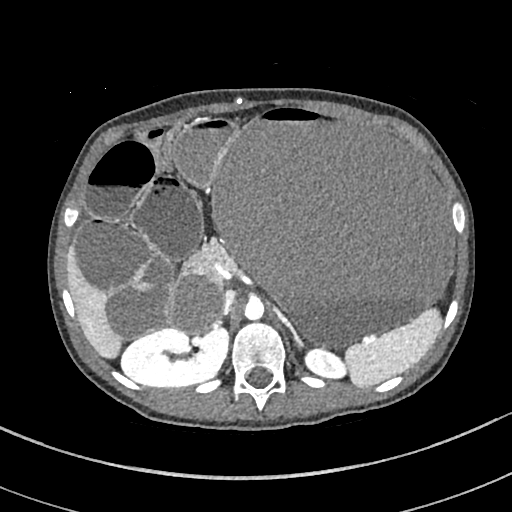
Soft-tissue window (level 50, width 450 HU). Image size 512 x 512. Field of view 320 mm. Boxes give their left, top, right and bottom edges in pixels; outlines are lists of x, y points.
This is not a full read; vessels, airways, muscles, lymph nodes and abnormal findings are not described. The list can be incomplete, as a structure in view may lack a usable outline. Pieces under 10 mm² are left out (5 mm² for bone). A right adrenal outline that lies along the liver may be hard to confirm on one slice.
Transverse CT slice, 9-year-old girl, contrast given.
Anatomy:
[{"structure": "liver", "location": ["outline (71, 245) (74, 247) (74, 260) (81, 276) (88, 283) (101, 289) (105, 294) (105, 320) (120, 340) (120, 350) (115, 357) (107, 358) (97, 352) (84, 335) (80, 326) (68, 283) (67, 262)"]},
{"structure": "small intestine", "location": ["outline (125, 140) (134, 140) (147, 147) (153, 156) (156, 176) (174, 176) (183, 182) (193, 192) (203, 218) (201, 242) (175, 267) (168, 304) (170, 324) (132, 338) (121, 335) (111, 326) (106, 314) (107, 293) (83, 275) (74, 242) (83, 222) (82, 205) (88, 174) (108, 149)"]},
{"structure": "right kidney", "location": ["outline (220, 327) (228, 333) (227, 352) (218, 372) (205, 381) (180, 386) (145, 385) (130, 379) (122, 369) (121, 359) (124, 352) (140, 338) (168, 328) (183, 333) (188, 340) (184, 352) (175, 353) (164, 348) (160, 353) (167, 356) (170, 364) (175, 361) (187, 362) (199, 352) (202, 339)"]},
{"structure": "large intestine", "location": ["outline (178, 121) (182, 121) (183, 124) (174, 137) (169, 149) (169, 154) (174, 166) (174, 170) (169, 173) (157, 174) (156, 160) (152, 150) (145, 143) (132, 135) (135, 132) (141, 130) (154, 128)"]},
{"structure": "duodenum", "location": ["outline (190, 273) (202, 274) (211, 279) (219, 286) (224, 297) (224, 308) (219, 320) (211, 329) (199, 334) (186, 333) (177, 328) (171, 320) (170, 304) (173, 286) (178, 279)", "outline (218, 118) (230, 121) (237, 128) (237, 133) (222, 158) (211, 183) (206, 187) (199, 187) (180, 174) (173, 160) (172, 147) (176, 138) (187, 127) (201, 121)"]},
{"structure": "pancreas", "location": ["outline (213, 237) (219, 241) (237, 263) (242, 271) (241, 277) (234, 275) (218, 260) (215, 261) (213, 265) (223, 278) (221, 285) (210, 276) (199, 271) (189, 271) (181, 274) (180, 269) (184, 262)"]},
{"structure": "stomach", "location": ["outline (278, 107) (334, 114) (383, 130) (412, 149) (436, 175) (451, 212) (454, 257) (446, 287) (425, 309) (398, 325) (369, 333) (348, 345) (317, 346) (306, 338) (226, 246) (212, 214) (216, 176) (242, 129) (257, 116)"]},
{"structure": "spinal canal", "location": ["left=250, top=367, right=270, bottom=387"]},
{"structure": "left adrenal gland", "location": ["outline (272, 306) (275, 306) (291, 324) (301, 341) (301, 346) (297, 344) (294, 335) (288, 327) (281, 321) (273, 310)"]},
{"structure": "left kidney", "location": ["left=305, top=348, right=346, bottom=379"]},
{"structure": "spleen", "location": ["outline (432, 307) (439, 311) (441, 325) (432, 343) (416, 362) (400, 373) (375, 384) (360, 387) (353, 383) (345, 359) (349, 347) (355, 344) (369, 344) (413, 321)"]},
{"structure": "bones", "location": ["left=63, top=290, right=74, bottom=316", "left=64, top=208, right=77, bottom=225", "left=112, top=372, right=139, bottom=389", "left=196, top=380, right=219, bottom=393", "outline (255, 323) (269, 326) (274, 330) (281, 341) (284, 352) (282, 372) (285, 389) (283, 392) (273, 391) (270, 393) (261, 409) (258, 408) (250, 393) (240, 392) (236, 398) (234, 392) (236, 372) (232, 355) (235, 339) (240, 330) (249, 324) with a hole (257, 365) (265, 366) (272, 372) (272, 381) (263, 389) (254, 388) (245, 381) (245, 373) (251, 367)", "left=302, top=377, right=324, bottom=387", "left=376, top=377, right=401, bottom=391", "left=444, top=301, right=457, bottom=327", "left=452, top=204, right=464, bottom=231"]},
{"structure": "skin surface", "location": ["outline (221, 88) (317, 88) (386, 102) (419, 121) (455, 168) (469, 198) (473, 216) (475, 276) (471, 304) (461, 335) (448, 360) (433, 379) (411, 396) (381, 409) (316, 425) (261, 433) (197, 429) (142, 417) (104, 392) (71, 358) (52, 311) (47, 258) (54, 212) (78, 155) (101, 125) (120, 114) (178, 94)"]}]